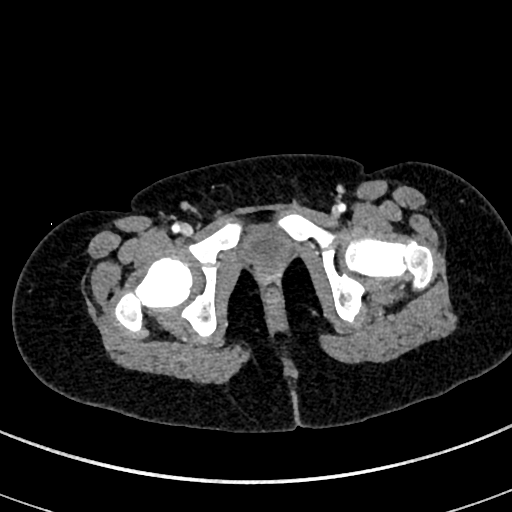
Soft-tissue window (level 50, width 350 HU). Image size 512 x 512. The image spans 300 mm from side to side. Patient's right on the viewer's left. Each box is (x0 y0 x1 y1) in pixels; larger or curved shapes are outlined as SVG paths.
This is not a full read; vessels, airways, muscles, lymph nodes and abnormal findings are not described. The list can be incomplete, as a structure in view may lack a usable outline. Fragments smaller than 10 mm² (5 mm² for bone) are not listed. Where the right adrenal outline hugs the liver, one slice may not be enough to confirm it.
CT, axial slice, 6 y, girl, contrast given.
Anatomy:
[{"structure": "urinary bladder", "location": ["(241 228 290 266)"], "area": "about 5.5 cm² on this slice"},
{"structure": "rectum", "location": ["(265 285 281 320)"], "area": "about 1.6 cm² on this slice"},
{"structure": "right proximal femur", "location": ["outline M163 258L178 260L189 269L192 280L189 294L184 301L172 306L142 305L140 307L141 327L136 331H131L119 322L114 308L125 294L135 290L150 266L156 260Z"], "area": "about 10.2 cm² on this slice"},
{"structure": "left proximal femur", "location": ["outline M370 237L392 243L414 241L419 246L426 247L432 257V273L428 283L421 289H414V274L409 269L396 276H370L349 270L345 262L348 245L354 240Z"], "area": "about 10.4 cm² on this slice"},
{"structure": "other bones", "location": ["outline M204 266L214 267L216 269L214 288V311L216 318V327L207 336L200 335L193 328L190 322L182 316L184 309L204 292L206 286V277L202 269V267Z", "outline M227 224H236L239 226L240 229L237 243L233 247L219 250L215 256L214 263L201 262L190 251V246L204 240Z", "outline M292 214L301 216L323 231L330 234L333 237L331 241L326 247H323L313 236H309L303 240H297L293 238L279 223L281 219Z", "outline M330 249L333 250L332 261L336 273L339 276L345 274L349 278L359 283L364 289L360 297V307L351 321L343 319L338 314L335 307L331 286L323 265L322 254L323 252Z"]},
{"structure": "outer skin contour", "location": ["outline M271 154L337 155L369 168L400 162H425L449 170L472 185L510 226V358L439 397L394 413L335 429H296L275 435H233L139 421L71 401L46 386L30 370L14 338L12 300L25 262L54 227L80 212L122 208L142 189L173 174L219 162Z"]}]